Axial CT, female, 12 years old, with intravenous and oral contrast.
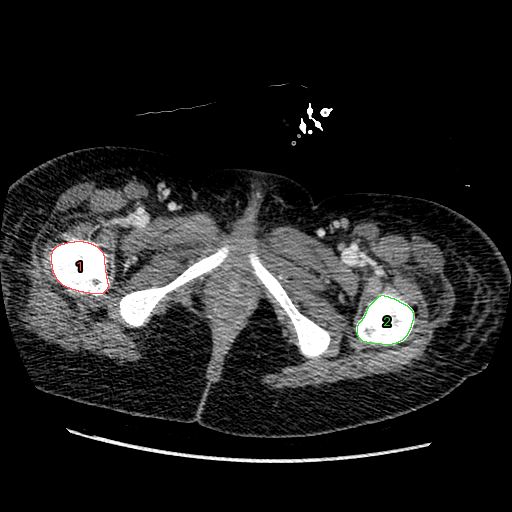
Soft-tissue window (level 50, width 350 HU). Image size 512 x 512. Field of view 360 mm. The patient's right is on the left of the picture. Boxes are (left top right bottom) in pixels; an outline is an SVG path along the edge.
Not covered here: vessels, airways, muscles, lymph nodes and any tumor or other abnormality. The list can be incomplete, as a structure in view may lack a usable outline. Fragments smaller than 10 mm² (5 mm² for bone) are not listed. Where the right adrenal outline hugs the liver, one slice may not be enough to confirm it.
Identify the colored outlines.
1: upper right femur
2: upper left femur
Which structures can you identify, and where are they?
- Upper right femur: outline M74 241L91 243L103 252L108 283V287L103 293H89L71 289L62 285L56 279L51 264L52 250L60 244Z
- Rectum: outline M221 309L229 310L237 314V321L235 324L226 330H221L216 322L217 314Z
- Upper left femur: outline M380 295L398 300L407 305L413 312V320L407 335L396 343L381 344L366 342L362 341L357 335L358 323L364 316L368 306Z
- Remaining bones: outline M223 248L227 251L217 265L165 293L141 324L132 325L121 315L120 302L127 295L142 290L162 288L170 284L197 262L220 250L222 251Z; outline M251 257L257 259L279 283L294 307L303 316L328 334L329 342L327 347L321 353L309 356L302 351L295 326L291 318L256 274Z
- Body surface (skin): outline M99 146L140 148L165 154L183 164L197 180L217 170L243 168L285 176L319 200L364 192L395 194L429 200L461 214L491 239L510 267V294L486 364L442 399L412 413L381 423L302 439L236 437L195 423L126 415L46 393L34 382L24 363L1 296V216L10 189L21 176L57 156Z